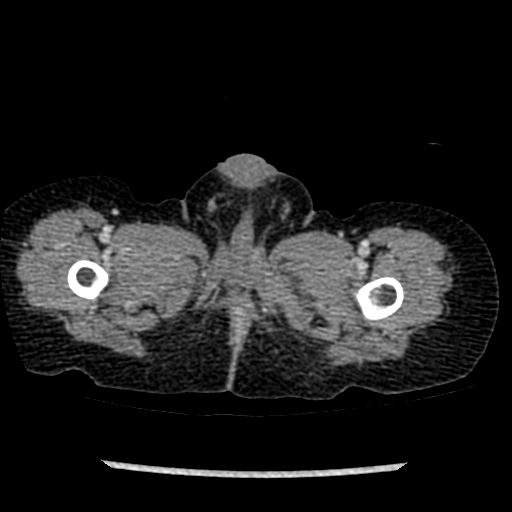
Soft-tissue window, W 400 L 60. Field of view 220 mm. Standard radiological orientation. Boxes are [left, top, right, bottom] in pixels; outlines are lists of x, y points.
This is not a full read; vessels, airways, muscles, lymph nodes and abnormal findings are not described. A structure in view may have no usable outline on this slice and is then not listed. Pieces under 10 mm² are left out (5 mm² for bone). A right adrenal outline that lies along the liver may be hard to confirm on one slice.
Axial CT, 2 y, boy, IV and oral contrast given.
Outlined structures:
| Label | Position |
|---|---|
| Upper right femur | outline 78,259 87,259 95,262 106,271 109,277 109,281 106,286 98,296 92,299 83,299 74,295 68,286 66,280 67,271 69,267 |
| Upper left femur | outline 379,277 392,277 401,283 404,290 404,303 395,313 388,317 379,321 371,321 363,315 358,307 355,300 355,292 361,285 |
| Body surface (skin) | outline 237,155 256,156 282,170 296,179 321,207 331,212 347,213 380,201 412,202 446,211 471,226 491,254 498,281 495,325 475,366 460,379 431,389 394,395 354,390 321,401 257,400 216,393 140,393 107,388 75,373 46,375 30,368 18,349 1,303 4,299 0,272 1,214 18,198 36,188 86,175 113,178 146,199 169,198 184,191 220,162 |